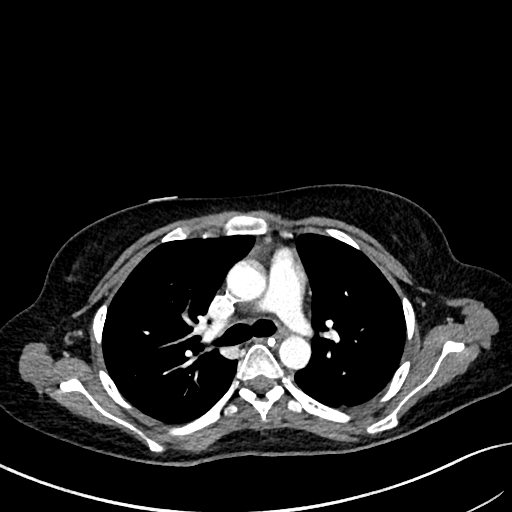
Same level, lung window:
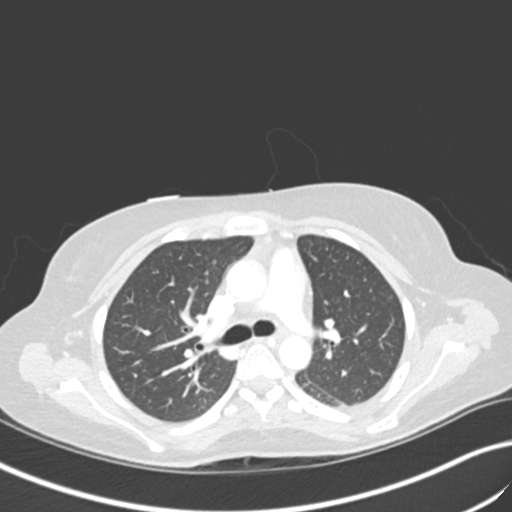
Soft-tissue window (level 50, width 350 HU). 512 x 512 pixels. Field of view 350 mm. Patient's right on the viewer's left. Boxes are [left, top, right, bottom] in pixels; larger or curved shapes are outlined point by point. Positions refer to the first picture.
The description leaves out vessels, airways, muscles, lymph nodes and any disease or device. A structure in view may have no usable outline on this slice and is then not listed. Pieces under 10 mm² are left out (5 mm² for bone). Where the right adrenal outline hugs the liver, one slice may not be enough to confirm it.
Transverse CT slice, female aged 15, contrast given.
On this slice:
| Organ or tissue | Where |
|---|---|
| Right lung | outline 234,235 250,235 254,244 228,270 206,313 200,315 193,325 193,332 208,344 235,324 263,320 265,334 219,349 226,358 236,360 236,369 227,390 203,414 182,423 165,423 150,417 122,395 106,368 102,333 110,302 130,272 156,246 174,240 |
| Spinal canal | outline 258,375 262,375 272,379 274,382 273,387 270,390 263,393 258,393 251,390 248,387 248,382 250,379 |
| Thymus | outline 259,239 264,241 270,247 271,255 268,265 262,263 250,254 |
| Esophagus | [262, 335, 281, 349] |
| Left lung | outline 303,233 329,236 364,253 385,276 401,301 406,339 400,362 384,388 359,405 326,405 305,393 295,382 296,372 310,359 314,336 311,291 295,244 296,238 with a hole 329,323 336,333 334,339 321,334 329,328 |
| Skeleton | outline 73,378 76,379 82,385 87,393 103,410 131,425 134,428 139,429 148,439 160,446 161,449 152,450 149,444 141,436 133,433 129,427 105,416 94,406 85,394 77,390 63,391 60,388 60,384 62,382 65,382; outline 103,306 105,306 106,311 101,330 101,338 98,342 94,335 93,322 96,314; outline 101,371 104,372 110,378 120,397 129,407 124,407 116,402 107,392 100,379 99,374; [162, 228, 185, 241]; outline 234,382 238,383 237,387 231,392 229,397 221,406 219,410 219,415 216,420 186,434 172,433 173,430 182,428 194,422 207,413 224,396; outline 236,216 247,216 256,219 261,219 265,224 265,230 259,233 252,231 228,234 229,229 226,225; outline 257,344 264,346 267,349 281,370 281,375 279,374 276,377 268,377 262,373 259,373 252,378 247,379 243,379 237,376 239,368 246,354 253,346; outline 277,385 282,388 283,392 270,406 265,415 265,419 262,419 261,414 255,407 250,402 244,399 239,393 242,388 245,388 255,394 254,399 256,401 267,402 268,398 266,394; outline 283,378 288,378 295,388 320,404 346,415 348,419 344,422 334,421 310,413 303,407 299,411 291,409 288,406 289,403 291,401 298,401 286,387 286,384 282,380; [327, 230, 358, 247]; outline 447,341 462,343 464,345 464,348 459,352 448,352 442,358 433,377 426,384 410,395 401,405 400,409 395,415 397,422 395,425 381,430 378,429 373,432 368,431 368,428 370,426 387,417 411,392 427,379 440,358 443,346; outline 406,362 409,363 409,367 400,388 391,397 386,400 382,400 388,392 397,370 401,365; outline 405,298 410,304 414,316 414,327 411,337 408,337 408,328 404,314 403,300 |
| Outer skin contour | outline 322,184 368,186 414,202 435,220 460,260 510,280 510,389 482,399 410,435 352,453 242,455 186,467 153,465 98,453 33,429 0,408 0,327 36,298 53,258 78,231 114,212 156,198 245,196 |